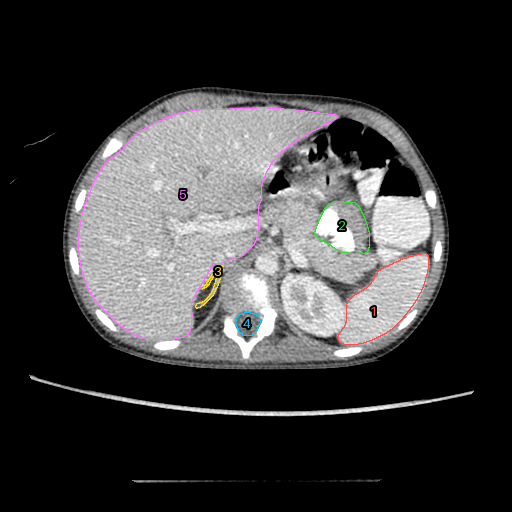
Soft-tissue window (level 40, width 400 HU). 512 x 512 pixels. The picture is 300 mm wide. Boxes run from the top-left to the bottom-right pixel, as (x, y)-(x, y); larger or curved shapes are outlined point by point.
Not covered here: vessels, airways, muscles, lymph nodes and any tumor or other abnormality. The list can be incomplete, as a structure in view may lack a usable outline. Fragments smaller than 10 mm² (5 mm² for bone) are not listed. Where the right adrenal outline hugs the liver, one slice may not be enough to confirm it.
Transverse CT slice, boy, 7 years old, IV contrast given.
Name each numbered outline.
1: spleen
2: small intestine
3: right adrenal gland
4: spinal canal
5: liver
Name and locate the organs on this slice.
| Structure | Location |
|---|---|
| Spinal canal | (235, 312)-(260, 335) |
| Liver | outline (256, 107) (304, 110) (337, 117) (291, 144) (272, 162) (261, 186) (256, 240) (243, 255) (211, 267) (191, 302) (188, 334) (174, 339) (145, 339) (134, 335) (116, 323) (94, 300) (80, 266) (80, 220) (98, 172) (135, 134) (168, 116) (199, 109) |
| Spleen | outline (421, 253) (428, 255) (427, 274) (421, 292) (403, 318) (392, 329) (372, 340) (358, 344) (339, 342) (337, 336) (346, 321) (347, 301) (365, 288) (381, 268) |
| Stomach | (264, 166)-(346, 200) |
| Pancreas | outline (277, 200) (300, 201) (314, 205) (319, 211) (311, 233) (316, 240) (339, 254) (371, 256) (377, 260) (377, 263) (357, 282) (351, 284) (318, 273) (303, 253) (284, 245) (282, 228) (267, 222) (264, 207) (269, 202) |
| Small intestine | (314, 201)-(369, 253) |
| Large intestine | outline (339, 117) (355, 118) (369, 124) (398, 150) (413, 169) (429, 212) (431, 227) (428, 239) (387, 263) (381, 264) (378, 259) (372, 238) (373, 211) (360, 201) (357, 181) (352, 178) (352, 173) (342, 174) (331, 166) (307, 171) (294, 161) (296, 148) (303, 140) |
| Right adrenal gland | outline (221, 265) (223, 266) (221, 276) (213, 295) (203, 305) (196, 308) (196, 303) (203, 301) (211, 292) (216, 278) (215, 274) (209, 284) (206, 287) (202, 288) (214, 269) (217, 266) |
| Left adrenal gland | (279, 254)-(292, 277) |
| Left kidney | outline (288, 274) (310, 275) (329, 287) (339, 297) (344, 312) (341, 325) (334, 335) (321, 336) (310, 333) (298, 327) (288, 317) (280, 294) (282, 281) |
| Skeleton | (69, 248)-(79, 273); (75, 190)-(86, 210); (96, 310)-(115, 330); (103, 138)-(121, 157); (155, 340)-(179, 350); outline (245, 274) (248, 276) (252, 274) (254, 277) (265, 282) (268, 303) (276, 313) (271, 332) (268, 335) (265, 335) (252, 347) (246, 358) (243, 356) (239, 345) (224, 332) (224, 322) (228, 317) (233, 322) (237, 334) (244, 341) (248, 342) (257, 336) (257, 330) (263, 318) (261, 312) (250, 307) (245, 307) (233, 314) (227, 312) (231, 305) (237, 303) (233, 298) (240, 286) (241, 279); (334, 347)-(361, 356); (398, 310)-(416, 329); (426, 191)-(435, 207); (434, 241)-(441, 261) |
| Outer skin contour | outline (209, 86) (357, 100) (383, 111) (411, 138) (441, 193) (447, 215) (449, 246) (443, 280) (431, 307) (411, 334) (392, 351) (373, 361) (342, 367) (192, 367) (144, 359) (121, 351) (106, 342) (88, 322) (70, 288) (62, 246) (66, 207) (80, 172) (105, 138) (135, 112) (168, 93) |